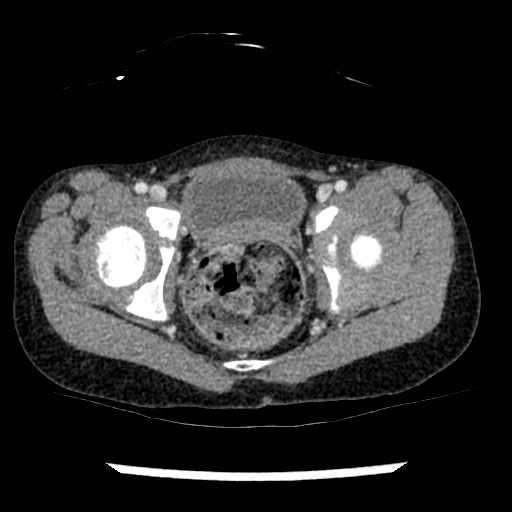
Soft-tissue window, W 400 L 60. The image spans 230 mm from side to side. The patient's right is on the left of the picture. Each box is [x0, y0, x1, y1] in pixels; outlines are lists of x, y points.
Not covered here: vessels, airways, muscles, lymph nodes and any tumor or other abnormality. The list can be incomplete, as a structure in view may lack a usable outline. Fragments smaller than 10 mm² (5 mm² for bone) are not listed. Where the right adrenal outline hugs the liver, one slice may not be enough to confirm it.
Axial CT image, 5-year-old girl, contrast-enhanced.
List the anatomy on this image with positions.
[{"structure": "head of the right femur", "location": ["outline 119,226 132,228 142,237 146,250 146,264 142,274 135,281 125,286 114,287 99,279 92,255 99,236 104,231"], "area": "area 5.4 cm²"},
{"structure": "rectum", "location": ["outline 255,235 281,241 298,259 305,279 303,310 293,329 276,344 250,351 225,349 205,338 186,314 182,304 184,281 193,264 210,249"], "area": "area 22.9 cm²"},
{"structure": "bladder", "location": ["outline 224,169 264,171 298,183 306,200 301,222 283,235 250,234 226,241 198,239 186,220 184,190 194,176"], "area": "area 15.1 cm²"},
{"structure": "head of the left femur", "location": ["[354, 236, 380, 264]"], "area": "area 1.2 cm²"},
{"structure": "remaining bones", "location": ["outline 161,247 173,247 174,252 164,276 162,287 162,300 166,311 166,317 163,320 154,320 132,313 128,311 126,307 131,303 131,296 136,290 145,283 153,281 158,276 162,266 160,252", "[145, 207, 180, 239]", "[224, 360, 270, 369]", "[315, 206, 338, 232]", "[323, 266, 340, 310]", "[328, 236, 336, 255]"]},
{"structure": "body surface (skin)", "location": ["outline 231,135 265,136 331,154 394,162 419,169 438,180 461,210 471,239 479,281 479,316 464,351 432,377 401,393 362,400 256,409 143,408 77,393 47,378 24,351 13,315 14,239 21,213 33,192 46,179 67,168 140,162 196,142"]}]